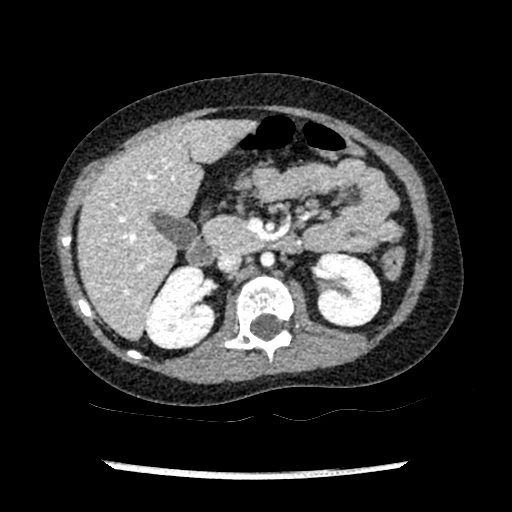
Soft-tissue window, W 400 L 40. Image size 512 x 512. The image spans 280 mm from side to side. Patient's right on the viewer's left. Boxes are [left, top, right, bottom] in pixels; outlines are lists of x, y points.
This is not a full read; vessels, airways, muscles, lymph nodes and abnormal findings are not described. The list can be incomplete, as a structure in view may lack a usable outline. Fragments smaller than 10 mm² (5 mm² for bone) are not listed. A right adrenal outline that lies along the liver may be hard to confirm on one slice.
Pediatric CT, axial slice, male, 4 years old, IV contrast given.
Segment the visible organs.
- Liver: outline 205,119 252,120 255,124 217,159 196,162 203,175 185,213 161,207 152,207 145,212 144,219 150,228 175,249 175,258 147,306 140,337 129,339 104,320 86,291 77,254 82,205 98,177 130,150 176,125
- Right kidney: outline 181,266 196,268 203,273 203,282 185,296 186,305 189,308 196,304 208,305 213,310 214,320 209,331 197,343 182,348 160,347 148,336 145,328 146,315 169,275
- Gallbladder: [146, 210, 196, 248]
- Duodenum: [185, 233, 215, 267]; [268, 237, 302, 253]
- Stomach: [198, 198, 212, 222]
- Pancreas: [202, 214, 261, 254]
- Small bowel: outline 349,157 362,160 367,167 383,172 389,187 400,197 398,209 388,215 404,228 397,243 382,241 370,252 313,252 304,248 302,235 306,229 334,219 339,215 339,207 355,207 361,202 355,186 260,203 249,194 233,188 234,181 252,168 278,167 283,172 291,166 308,162 336,166
- Large bowel: outline 269,114 294,115 334,128 354,141 369,156 363,159 345,154 336,160 330,160 299,142 289,148 267,153 239,151 237,146 240,138 249,133 264,116; [380, 246, 406, 280]
- Vertebral canal: [252, 314, 280, 339]
- Left kidney: outline 330,253 346,254 361,260 377,278 381,294 379,308 371,319 361,325 342,325 329,321 322,315 318,307 318,297 324,290 334,289 345,297 350,294 318,262 323,254
- Bone: [64, 239, 69, 244]; [78, 300, 90, 315]; [128, 351, 141, 358]; outline 262,276 279,281 287,289 293,304 293,310 286,320 273,313 263,311 250,322 249,330 251,333 266,342 283,331 289,334 290,342 286,346 277,347 271,358 259,346 245,349 224,345 227,341 235,339 240,332 237,301 243,287
- Body surface (skin): outline 254,73 289,74 337,86 375,105 412,136 437,172 454,215 463,262 463,286 457,312 444,336 427,355 407,370 377,383 357,387 287,387 198,407 172,406 140,399 105,382 84,365 64,341 52,319 44,294 39,259 40,231 48,200 69,155 95,126 114,112 145,96 180,84